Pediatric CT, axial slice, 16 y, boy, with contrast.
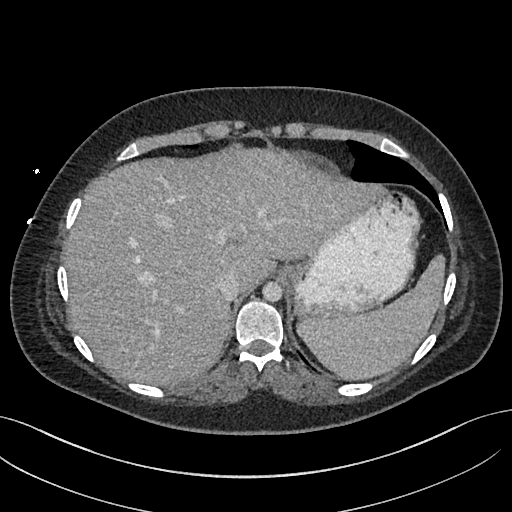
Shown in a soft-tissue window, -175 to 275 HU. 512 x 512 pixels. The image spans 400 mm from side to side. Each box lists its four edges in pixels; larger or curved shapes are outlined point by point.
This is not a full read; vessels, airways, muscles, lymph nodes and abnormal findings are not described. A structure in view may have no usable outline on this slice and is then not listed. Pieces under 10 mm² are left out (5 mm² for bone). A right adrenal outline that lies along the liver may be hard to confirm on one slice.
Outlined structures:
The liver is at outline (244, 148) (275, 150) (336, 180) (374, 183) (385, 189) (330, 228) (305, 258) (277, 262) (231, 302) (225, 342) (216, 360) (205, 371) (187, 381) (165, 385) (130, 381) (119, 376) (80, 336) (70, 310) (69, 244) (87, 185) (122, 165) (140, 160) (192, 159); area 274.4 cm². The vertebral canal is at left=251, top=340, right=267, bottom=354. The esophagus is at left=277, top=265, right=294, bottom=277; area 1.1 cm². Stomach: outline (387, 191) (396, 191) (410, 198) (420, 217) (414, 267) (406, 285) (378, 307) (363, 313) (298, 317) (293, 303) (296, 267) (334, 227); area 67.9 cm². The spleen is at outline (439, 254) (444, 258) (444, 276) (435, 313) (415, 349) (396, 367) (369, 377) (344, 379) (323, 364) (299, 334) (298, 325) (309, 318) (353, 317) (394, 303) (418, 283) (429, 263); area 50.0 cm². Left lung at outline (350, 141) (359, 142) (406, 162) (416, 170) (433, 189) (437, 195) (438, 205) (410, 183) (359, 181) (355, 179) (352, 176) (352, 169) (356, 158) (350, 150) (348, 144); area 13.5 cm². Bone: left=57, top=267, right=67, bottom=299; outline (75, 199) (79, 199) (81, 202) (80, 207) (73, 223) (69, 227) (67, 227) (66, 220) (68, 210); outline (76, 336) (80, 337) (83, 340) (91, 352) (93, 360) (92, 361) (89, 360) (76, 346) (74, 342) (74, 338); outline (132, 144) (135, 144) (137, 154) (130, 157) (126, 157) (124, 159) (118, 159) (121, 154); left=129, top=384, right=162, bottom=397; left=236, top=302, right=283, bottom=370; left=339, top=383, right=371, bottom=396; outline (385, 138) (399, 147) (406, 155) (395, 155) (383, 151) (380, 148) (380, 146); outline (433, 334) (435, 336) (435, 341) (433, 345) (418, 360) (413, 363) (412, 362) (416, 352) (425, 340); outline (440, 194) (444, 196) (449, 206) (452, 223) (451, 229) (449, 228) (444, 215) (444, 211) (439, 197); left=444, top=274, right=455, bottom=303. The body surface (skin) is at outline (226, 86) (305, 86) (368, 96) (390, 104) (420, 122) (453, 155) (487, 215) (499, 251) (503, 279) (501, 313) (493, 340) (470, 369) (419, 393) (398, 407) (350, 425) (284, 435) (217, 435) (141, 421) (57, 385) (28, 360) (18, 342) (10, 312) (12, 270) (28, 223) (60, 169) (95, 130) (123, 110) (164, 94).